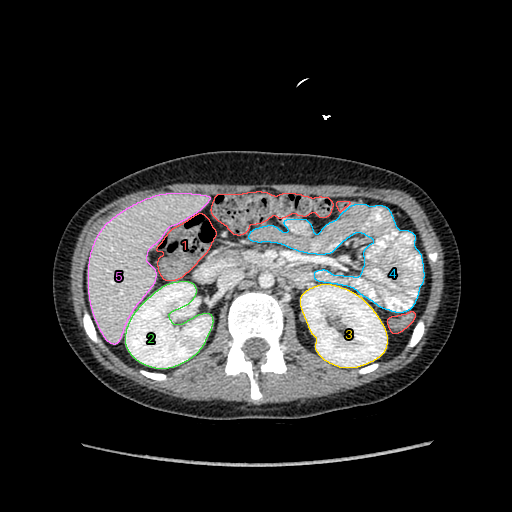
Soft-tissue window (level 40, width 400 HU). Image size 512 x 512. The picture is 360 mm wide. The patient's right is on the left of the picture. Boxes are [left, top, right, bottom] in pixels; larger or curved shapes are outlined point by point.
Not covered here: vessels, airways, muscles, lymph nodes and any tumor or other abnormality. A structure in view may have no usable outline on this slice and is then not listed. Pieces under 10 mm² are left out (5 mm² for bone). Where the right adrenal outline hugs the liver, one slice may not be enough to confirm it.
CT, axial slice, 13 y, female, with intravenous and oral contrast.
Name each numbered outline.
1: large intestine
2: right kidney
3: left kidney
4: small intestine
5: liver
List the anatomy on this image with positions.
Spinal canal: outline 253,337 262,338 267,343 267,350 260,356 251,357 243,351 242,347 245,341
Liver: outline 166,193 200,194 210,199 196,213 170,226 148,250 146,260 155,269 155,281 130,314 119,341 110,343 98,327 89,300 88,264 92,246 104,225 117,214 146,198
Pancreas: outline 247,250 257,250 263,255 264,259 261,266 249,265 246,262 244,253
Duodenum: outline 225,250 235,250 239,252 243,258 243,263 241,265 232,266 224,269 209,283 199,283 193,279 192,273 200,264 212,256; outline 289,271 308,271 313,276 308,281 296,282 286,274
Small intestine: outline 354,204 387,207 396,226 415,235 414,245 421,254 424,277 410,309 391,311 378,306 352,287 314,278 314,272 322,269 334,275 359,276 364,265 363,251 373,242 363,233 354,233 325,254 307,253 280,243 257,242 248,238 250,231 267,225 286,232 288,230 283,223 286,219 306,219 317,234
Large intestine: outline 198,213 204,214 216,231 209,249 182,277 175,280 163,279 157,266 158,258 163,253 156,250 157,246 172,228; outline 256,191 267,192 275,196 282,193 295,193 312,198 328,197 333,206 330,214 326,217 319,217 314,212 306,216 292,213 282,218 273,215 261,223 251,224 248,230 240,235 233,234 212,215 210,209 217,194 241,194; [336, 201, 350, 212]; outline 410,311 413,311 415,313 413,321 402,331 398,333 392,333 388,327 387,319 391,316 405,314
Right kidney: outline 178,281 193,283 196,293 188,304 168,315 171,321 181,324 198,314 209,313 213,320 211,329 202,347 188,360 168,368 145,365 128,351 125,344 126,328 134,312 148,297 162,286
Left kidney: outline 320,284 345,288 361,297 373,309 387,335 386,348 379,357 357,367 339,367 318,354 315,349 316,338 302,312 300,297 309,288
Bones: outline 86,314 91,320 94,327 97,340 92,339 86,332 83,322 83,318; [141, 370, 165, 380]; outline 252,292 267,294 280,306 283,326 277,339 277,346 286,367 285,371 279,374 262,371 261,367 267,360 266,353 270,348 268,342 258,336 249,337 243,342 240,349 244,353 244,359 251,363 252,379 261,394 259,399 251,397 251,380 245,372 228,375 225,371 228,354 234,343 228,325 230,307 237,299; [360, 364, 377, 373]; [410, 322, 424, 346]; [429, 253, 436, 260]
Skin surface: outline 225,150 314,154 362,162 403,176 433,201 449,225 457,245 461,289 449,336 430,365 413,382 381,401 310,417 198,419 151,409 123,397 101,382 79,359 62,332 52,291 56,251 74,214 96,193 143,168 183,156